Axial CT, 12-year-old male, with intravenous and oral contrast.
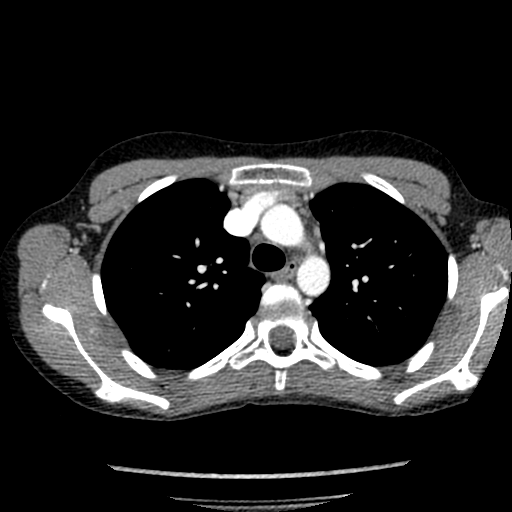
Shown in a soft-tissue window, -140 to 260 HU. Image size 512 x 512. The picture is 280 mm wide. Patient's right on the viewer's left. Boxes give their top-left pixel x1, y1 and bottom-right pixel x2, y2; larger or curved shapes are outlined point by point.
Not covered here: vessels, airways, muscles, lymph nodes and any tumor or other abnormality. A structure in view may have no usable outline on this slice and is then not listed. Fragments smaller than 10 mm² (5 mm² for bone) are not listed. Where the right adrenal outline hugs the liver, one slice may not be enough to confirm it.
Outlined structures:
[{"structure": "right lung", "location": ["outline [187, 180, 206, 180, 225, 195, 229, 207, 221, 226, 231, 236, 244, 239, 249, 248, 247, 262, 239, 269, 259, 272, 263, 282, 257, 307, 235, 340, 194, 367, 166, 367, 144, 360, 108, 309, 102, 286, 102, 265, 112, 238, 129, 214, 157, 192] with a hole [199, 263, 212, 264, 205, 274, 200, 275, 195, 269] with a hole [190, 278, 198, 283, 207, 280, 209, 284, 196, 290, 194, 285, 187, 283]"]},
{"structure": "thymus", "location": ["x1=241 y1=184 x2=280 y2=201"]},
{"structure": "vertebral canal", "location": ["outline [278, 327, 287, 327, 293, 332, 293, 340, 285, 348, 278, 348, 274, 346, 270, 341, 271, 331]"]},
{"structure": "esophagus", "location": ["x1=278 y1=261 x2=296 y2=279"]},
{"structure": "left lung", "location": ["outline [340, 184, 368, 186, 388, 196, 414, 214, 430, 230, 445, 253, 447, 285, 441, 306, 423, 342, 399, 361, 372, 364, 354, 359, 327, 340, 312, 312, 311, 306, 330, 286, 332, 268, 320, 221, 310, 205, 321, 193] with a hole [370, 237, 372, 240, 359, 250, 349, 246, 353, 241, 360, 243] with a hole [365, 273, 370, 277, 369, 281, 360, 285, 357, 294, 353, 293, 350, 281]"]},
{"structure": "bone", "location": ["outline [46, 304, 66, 309, 70, 313, 73, 328, 84, 351, 112, 381, 133, 390, 162, 397, 168, 402, 168, 406, 164, 409, 152, 402, 129, 397, 122, 398, 117, 401, 111, 401, 100, 397, 96, 393, 102, 384, 100, 376, 79, 351, 68, 330, 63, 325, 52, 321, 44, 314, 42, 310]", "outline [95, 275, 99, 277, 101, 284, 101, 290, 105, 305, 104, 314, 99, 310, 93, 297, 92, 278]", "outline [124, 350, 130, 352, 140, 359, 149, 368, 154, 377, 149, 378, 143, 376, 133, 369, 122, 355, 122, 352]", "outline [169, 176, 175, 177, 171, 183, 154, 191, 143, 199, 139, 201, 138, 200, 140, 194, 148, 186, 158, 180]", "outline [290, 316, 301, 317, 307, 326, 307, 340, 318, 350, 321, 348, 311, 339, 315, 322, 320, 335, 327, 343, 348, 358, 375, 368, 380, 375, 375, 379, 365, 379, 341, 368, 335, 358, 335, 362, 325, 369, 314, 361, 304, 358, 284, 367, 276, 367, 265, 360, 255, 359, 238, 369, 228, 360, 217, 371, 206, 376, 195, 379, 189, 376, 192, 371, 234, 343, 243, 334, 247, 322, 251, 324, 254, 336, 240, 352, 258, 338, 258, 325, 261, 322, 264, 320, 273, 322] with a hole [280, 323, 291, 327, 295, 331, 297, 340, 295, 349, 286, 357, 277, 356, 268, 343, 269, 330]", "outline [259, 164, 298, 164, 308, 171, 311, 182, 309, 185, 295, 185, 289, 181, 284, 180, 281, 180, 277, 185, 272, 185, 273, 183, 269, 180, 261, 182, 248, 182, 238, 185, 230, 182, 232, 171, 235, 168, 242, 166, 257, 166]", "outline [274, 285, 285, 285, 293, 288, 297, 292, 300, 303, 296, 302, 293, 299, 283, 299, 276, 303, 264, 304, 262, 301, 265, 291, 270, 286]", "x1=276 y1=371 x2=285 y2=389", "outline [368, 174, 381, 178, 391, 185, 401, 195, 403, 198, 403, 202, 399, 201, 381, 189, 369, 183, 364, 177]", "outline [502, 287, 507, 289, 507, 294, 488, 313, 482, 334, 467, 363, 469, 371, 477, 378, 476, 381, 469, 387, 457, 389, 449, 379, 445, 379, 422, 388, 409, 395, 401, 402, 396, 403, 394, 399, 398, 394, 445, 373, 459, 362, 475, 337, 480, 319, 481, 297, 484, 294, 497, 291]", "outline [430, 342, 432, 343, 433, 348, 426, 361, 418, 369, 408, 371, 407, 370, 411, 359, 425, 345]", "outline [450, 256, 455, 261, 458, 274, 457, 286, 451, 298, 448, 294, 448, 261]"]},
{"structure": "body surface (skin)", "location": ["outline [366, 129, 396, 132, 429, 144, 447, 158, 475, 195, 496, 204, 510, 215, 510, 301, 489, 360, 471, 393, 457, 407, 433, 415, 381, 417, 312, 405, 251, 405, 178, 421, 127, 419, 78, 405, 49, 383, 20, 351, 1, 298, 1, 246, 28, 216, 64, 195, 91, 162, 109, 147, 128, 138, 159, 131, 191, 132, 244, 142, 293, 142]"]}]